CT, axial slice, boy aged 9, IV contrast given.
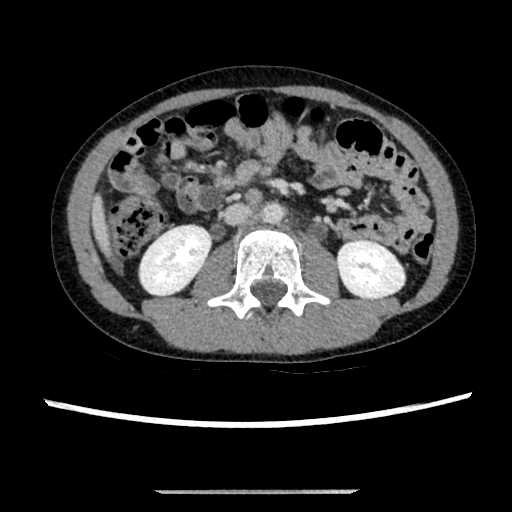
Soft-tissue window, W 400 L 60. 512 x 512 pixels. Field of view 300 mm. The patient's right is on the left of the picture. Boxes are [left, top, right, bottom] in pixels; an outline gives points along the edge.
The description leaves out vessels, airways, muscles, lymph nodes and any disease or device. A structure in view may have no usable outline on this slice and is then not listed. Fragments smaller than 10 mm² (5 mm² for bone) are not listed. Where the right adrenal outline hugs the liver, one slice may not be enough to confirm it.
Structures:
| Label | Position |
|---|---|
| Liver | outline 96,192 100,194 103,205 103,212 111,250 111,257 109,259 106,258 100,248 95,238 92,226 92,203 94,194 |
| Small intestine | outline 241,92 258,93 293,127 309,124 312,127 311,139 323,144 333,138 334,126 340,119 359,116 373,121 399,151 405,152 417,164 417,185 431,203 427,212 433,221 431,230 419,233 411,241 405,256 371,237 342,240 336,228 336,221 341,217 373,213 379,213 385,219 395,217 399,210 388,192 391,182 364,177 358,190 336,186 319,191 306,179 313,169 312,162 301,159 290,150 265,177 231,190 215,209 190,215 179,210 170,190 160,188 153,194 144,194 119,191 110,185 107,176 110,159 140,124 154,116 183,116 192,105 214,98 222,97 233,102 |
| Large intestine | outline 134,194 156,200 165,209 170,221 135,256 122,259 112,247 107,209 113,200; outline 290,95 295,95 303,98 313,106 320,105 327,112 327,116 322,121 313,121 302,113 295,116 290,115 282,104 284,99; outline 425,232 431,232 433,234 434,246 429,261 426,264 421,264 413,258 411,254 411,245 420,235 |
| Right kidney | outline 183,224 195,224 207,231 211,239 207,256 197,273 182,289 166,296 152,295 140,284 138,269 142,255 163,232 |
| Left kidney | outline 360,239 371,240 385,247 402,265 405,282 396,292 376,299 365,299 355,295 344,285 338,271 337,253 346,242 |
| Skeleton | outline 258,230 280,232 293,241 299,256 304,285 326,297 329,303 307,302 301,314 297,315 288,307 278,305 288,288 281,279 271,275 255,279 250,284 250,293 258,300 259,305 251,307 242,318 227,305 208,304 212,298 222,296 232,289 236,282 239,244 247,235 |
| Outer skin contour | outline 250,64 312,70 364,88 412,116 449,153 471,199 475,253 462,291 434,322 397,343 315,363 202,362 153,355 128,347 97,328 70,300 54,266 50,221 56,188 78,149 117,112 161,87 201,72 |